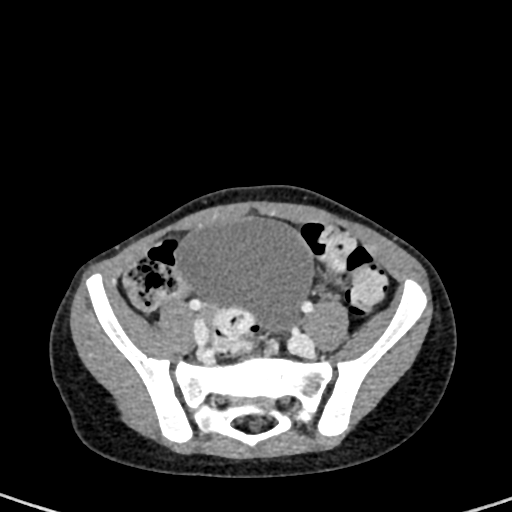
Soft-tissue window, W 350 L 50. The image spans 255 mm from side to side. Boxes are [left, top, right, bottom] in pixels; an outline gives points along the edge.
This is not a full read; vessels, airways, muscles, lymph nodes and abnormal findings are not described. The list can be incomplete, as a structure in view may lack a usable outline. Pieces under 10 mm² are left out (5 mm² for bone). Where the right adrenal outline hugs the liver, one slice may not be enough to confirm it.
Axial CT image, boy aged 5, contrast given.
On this slice:
| Structure | Location |
|---|---|
| Large intestine | outline 167,237 175,237 179,241 177,260 179,269 189,287 190,295 186,299 170,297 153,311 144,312 137,309 128,299 121,276 152,244; outline 222,308 243,310 250,314 260,326 257,343 248,354 221,358 214,352 210,342 210,322 214,314; outline 308,221 324,222 346,230 369,251 384,270 388,279 386,296 365,317 356,317 348,310 341,292 328,273 310,255 298,233 300,224; 25.3 cm² |
| Urinary bladder | outline 244,218 272,219 290,226 311,264 309,286 297,317 291,326 278,333 263,327 243,308 216,303 198,295 187,282 180,265 180,247 193,230; 27.1 cm² |
| Bones | outline 94,274 101,276 109,305 129,340 146,357 169,361 168,373 174,395 191,430 191,436 186,441 172,441 162,433 154,405 142,378 102,327 86,285 86,281; outline 258,358 299,363 326,362 330,366 331,377 325,384 315,410 308,413 308,419 299,417 304,409 303,404 298,397 290,394 273,398 264,395 234,396 210,391 196,407 191,407 175,373 180,362 202,367 225,367; outline 203,406 218,412 225,412 230,408 243,406 253,406 257,408 260,411 237,415 229,423 235,430 247,435 260,434 274,428 279,421 271,413 272,411 287,417 290,421 290,426 285,431 261,439 253,445 250,445 239,439 217,431 202,430 196,421 195,415; outline 406,280 415,282 425,295 426,303 422,312 364,376 351,406 346,428 336,435 324,435 320,432 318,424 339,375 338,363 359,358 382,336 400,304 |
| Skin surface | outline 267,184 297,186 326,196 397,235 432,265 449,298 456,330 453,369 437,407 410,438 388,453 359,465 316,474 248,479 178,476 128,467 98,455 74,431 52,379 48,358 52,320 73,277 92,257 190,200 226,188 |